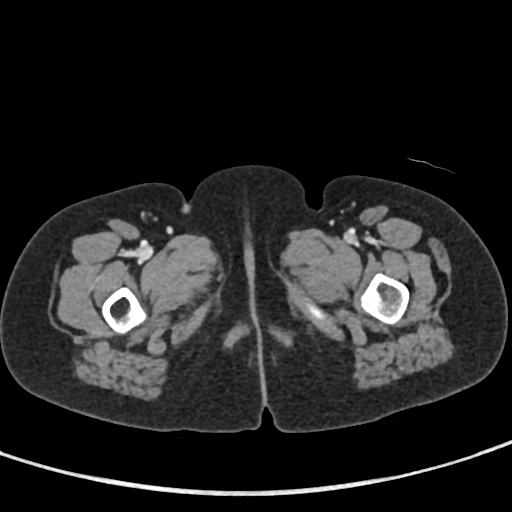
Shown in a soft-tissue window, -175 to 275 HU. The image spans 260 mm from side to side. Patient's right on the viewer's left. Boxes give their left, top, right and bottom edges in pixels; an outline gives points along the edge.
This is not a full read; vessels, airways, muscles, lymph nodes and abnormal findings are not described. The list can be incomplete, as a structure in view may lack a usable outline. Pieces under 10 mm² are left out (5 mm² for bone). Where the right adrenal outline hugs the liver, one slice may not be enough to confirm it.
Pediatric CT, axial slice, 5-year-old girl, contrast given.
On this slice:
[{"structure": "upper right femur", "location": ["outline (121, 288) (126, 288) (130, 291) (145, 314) (141, 322) (123, 333) (118, 332) (112, 328) (105, 319) (102, 312) (102, 307) (105, 301)"], "area": "area 3.4 cm²"},
{"structure": "upper left femur", "location": ["outline (378, 274) (399, 282) (406, 287) (408, 292) (406, 307) (401, 316) (393, 323) (386, 323) (382, 321) (366, 310) (362, 303) (362, 296) (372, 280)"], "area": "area 4.3 cm²"},
{"structure": "body surface (skin)", "location": ["outline (246, 165) (284, 170) (311, 194) (317, 194) (331, 181) (343, 176) (369, 176) (413, 186) (450, 205) (485, 244) (510, 299) (510, 334) (492, 370) (472, 387) (443, 401) (354, 427) (312, 433) (291, 433) (269, 424) (239, 433) (157, 434) (132, 431) (66, 413) (32, 395) (15, 380) (1, 362) (1, 291) (25, 245) (44, 222) (71, 204) (103, 193) (145, 183) (161, 183) (185, 190) (214, 172)"]}]